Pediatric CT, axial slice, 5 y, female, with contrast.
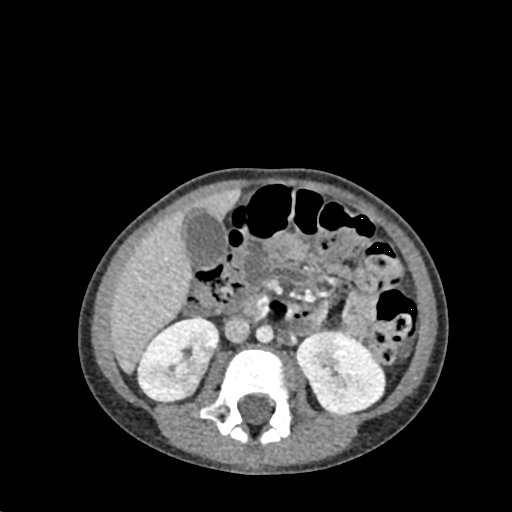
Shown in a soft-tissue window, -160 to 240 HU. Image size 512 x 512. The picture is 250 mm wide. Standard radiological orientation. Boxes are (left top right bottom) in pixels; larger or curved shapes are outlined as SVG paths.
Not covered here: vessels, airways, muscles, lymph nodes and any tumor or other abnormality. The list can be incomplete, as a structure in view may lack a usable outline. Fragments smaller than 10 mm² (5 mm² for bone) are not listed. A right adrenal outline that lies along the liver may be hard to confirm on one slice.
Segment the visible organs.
| Structure | Location |
|---|---|
| Liver | outline M234 189L240 193L223 215L202 203L191 205L181 214L177 237L190 271L183 302L175 315L148 340L133 371L129 374L124 372L112 344L111 306L129 258L148 234L178 209Z |
| Right kidney | outline M188 319H205L215 326L218 334L215 348L192 393L176 400L153 399L144 392L138 381V367L142 355L149 343L162 331Z |
| Gallbladder | (179 206 226 267) |
| Large intestine | outline M241 203L246 211V224L245 243L239 264L245 284V293L225 313L191 317L185 313L184 304L190 289L193 271L211 268L222 259L228 249L230 214L233 208Z; outline M331 201L352 212L369 216L376 225L377 233L390 241L401 260L402 273L398 285L415 302L417 322L413 336L401 344L390 365L381 363L370 349L375 297L360 287L353 261L347 258L331 265L316 250L319 215L323 206Z |
| Duodenum | (241 303 256 317) |
| Small intestine | outline M267 183L310 188L323 195L325 200L316 220L315 252L326 265L348 267L357 287L373 297L372 319L365 337H354L335 329L310 334L285 332L268 322V301L264 293L254 302L246 299L248 290L242 258L247 242V203L252 192Z |
| Left kidney | outline M320 332H339L348 336L362 345L379 365L384 375V389L373 404L351 413H337L328 410L319 401L298 364L297 352L308 337Z |
| Skeleton | outline M245 350L269 352L280 362V386L286 392L285 401L290 422L289 433L285 437L281 436L278 441L265 443L261 441L263 434L273 427L270 420L276 410L275 400L265 392L246 393L236 402L241 421L234 427L240 428L247 436L245 441L236 439L229 433L224 435L214 419L200 416L201 410L208 408L219 397L232 360Z |
| Outer skin contour | outline M228 168L311 169L345 178L395 210L418 235L435 264L448 318L447 345L439 377L425 404L405 427L358 457L314 471L266 475L233 473L195 465L162 453L126 432L104 411L86 382L78 352V323L86 289L103 255L127 225L164 195L200 175Z |